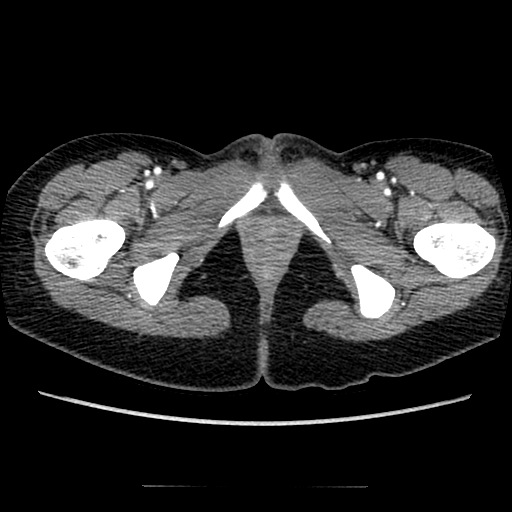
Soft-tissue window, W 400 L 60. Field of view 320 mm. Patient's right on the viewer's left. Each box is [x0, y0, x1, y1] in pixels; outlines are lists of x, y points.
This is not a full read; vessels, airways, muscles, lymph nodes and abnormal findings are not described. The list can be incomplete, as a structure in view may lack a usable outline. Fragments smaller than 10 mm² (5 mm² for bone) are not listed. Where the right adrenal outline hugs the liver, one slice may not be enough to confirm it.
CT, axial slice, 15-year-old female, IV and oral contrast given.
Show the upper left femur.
Outline 437,223 474,223 481,226 495,239 491,258 484,266 469,275 454,277 444,274 437,266 417,254 413,245 414,237 420,230; area 13.3 cm².
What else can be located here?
- Upper right femur: outline 92,220 115,222 124,233 122,243 106,259 103,270 95,276 82,278 66,275 53,267 45,249 46,243 53,234 61,228; area 13.3 cm²
- Remaining bones: outline 172,252 177,255 178,259 171,274 168,285 158,301 154,305 151,305 140,296 134,283 134,271 139,266 162,258; outline 256,183 259,183 261,185 265,193 263,199 249,211 234,218 225,225 221,226 220,221 224,214 236,204; outline 284,183 291,189 298,200 315,218 328,240 323,239 312,231 282,204 277,195 277,192 281,185; [352, 265, 394, 317]
- Body surface (skin): outline 106,132 158,136 201,152 217,150 249,134 278,133 298,134 334,150 396,138 437,138 482,150 493,163 510,213 510,297 497,334 486,344 428,369 402,377 377,378 346,389 287,391 260,384 226,392 187,391 145,383 101,369 24,335 12,325 1,297 1,214 8,194 16,180 49,151 70,140